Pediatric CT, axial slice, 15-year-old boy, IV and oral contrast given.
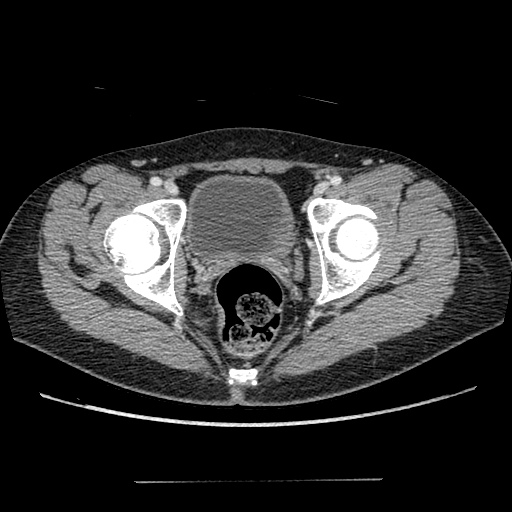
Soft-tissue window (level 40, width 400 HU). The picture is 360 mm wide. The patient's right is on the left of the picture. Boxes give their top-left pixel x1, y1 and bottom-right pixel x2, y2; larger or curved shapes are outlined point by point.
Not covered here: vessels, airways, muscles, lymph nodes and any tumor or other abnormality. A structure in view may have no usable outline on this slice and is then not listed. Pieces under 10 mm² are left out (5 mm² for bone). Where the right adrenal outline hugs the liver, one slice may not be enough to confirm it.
Outlined structures:
Urinary bladder at outline [228, 174, 265, 178, 278, 184, 283, 191, 290, 218, 286, 248, 281, 257, 213, 261, 197, 257, 189, 249, 186, 226, 193, 189, 206, 178]. The rectum is at outline [246, 261, 261, 264, 276, 276, 284, 291, 284, 308, 277, 333, 270, 345, 252, 359, 238, 360, 231, 357, 220, 342, 213, 291, 216, 279, 223, 270]. The right femoral head is at outline [130, 214, 140, 215, 150, 221, 157, 230, 159, 240, 159, 255, 156, 260, 146, 269, 137, 272, 123, 272, 116, 268, 104, 248, 104, 238, 109, 225, 118, 218]. Left femoral head: x1=338 y1=219 x2=377 y2=258. Other bones: outline [159, 199, 179, 199, 186, 208, 184, 223, 179, 234, 180, 239, 173, 259, 173, 289, 175, 298, 181, 307, 181, 315, 169, 311, 157, 302, 135, 292, 124, 279, 127, 273, 142, 272, 157, 260, 163, 262, 168, 257, 170, 246, 164, 227, 151, 216, 134, 209, 143, 203]; x1=230 y1=369 x2=256 y2=384; outline [318, 197, 363, 205, 376, 216, 370, 218, 357, 213, 338, 221, 327, 236, 327, 244, 331, 252, 350, 262, 361, 262, 370, 254, 372, 256, 379, 254, 377, 263, 365, 281, 353, 291, 331, 299, 324, 307, 315, 305, 314, 301, 315, 296, 322, 290, 322, 276, 320, 255, 307, 210, 310, 202]; x1=378 y1=236 x2=382 y2=240. Skin surface at outline [221, 128, 269, 128, 379, 148, 405, 156, 435, 173, 473, 204, 510, 251, 510, 295, 499, 323, 416, 369, 375, 387, 321, 403, 279, 409, 193, 407, 144, 397, 94, 379, 20, 342, 12, 331, 1, 295, 0, 239, 26, 198, 52, 177, 97, 156].